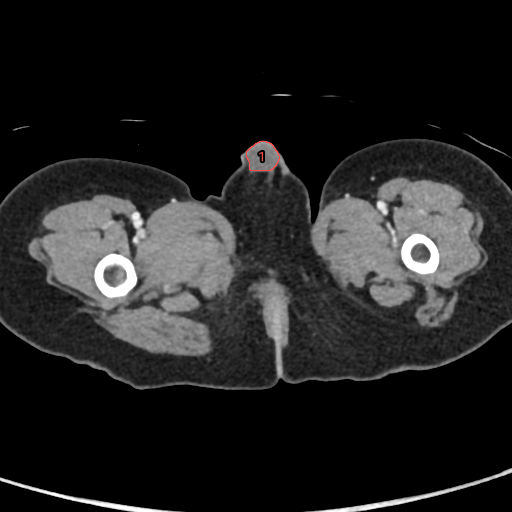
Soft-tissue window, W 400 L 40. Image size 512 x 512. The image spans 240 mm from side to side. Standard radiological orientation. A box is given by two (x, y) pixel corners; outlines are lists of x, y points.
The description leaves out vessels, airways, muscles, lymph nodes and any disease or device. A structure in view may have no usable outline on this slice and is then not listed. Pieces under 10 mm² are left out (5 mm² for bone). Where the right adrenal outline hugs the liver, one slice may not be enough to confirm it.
CT, axial slice, 2-year-old boy, with contrast.
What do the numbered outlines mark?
1: gonad (testis)
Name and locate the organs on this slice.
| Structure | Location |
|---|---|
| Gonad (testis) | outline (259, 141) (266, 141) (271, 143) (279, 155) (279, 159) (276, 165) (270, 170) (249, 169) (249, 162) (246, 157) (246, 151); 1.8 cm² |
| Bones | outline (110, 254) (118, 254) (126, 258) (133, 266) (135, 272) (134, 285) (125, 294) (114, 297) (105, 295) (96, 284) (94, 278) (94, 273) (98, 263); outline (413, 234) (421, 234) (425, 236) (435, 245) (437, 249) (439, 256) (438, 263) (436, 268) (430, 273) (419, 273) (414, 271) (409, 268) (402, 259) (402, 246) (405, 241) |
| Skin surface | outline (402, 138) (429, 138) (468, 150) (510, 182) (511, 324) (454, 361) (430, 369) (363, 381) (303, 381) (263, 389) (214, 389) (184, 384) (146, 389) (37, 349) (1, 328) (1, 196) (45, 166) (70, 158) (113, 158) (137, 162) (172, 174) (194, 198) (202, 200) (222, 191) (229, 175) (252, 143) (267, 139) (301, 179) (309, 194) (311, 216) (314, 218) (323, 186) (345, 158) (373, 144) |